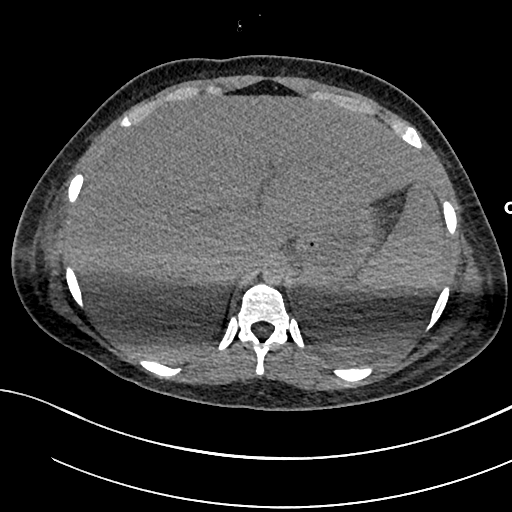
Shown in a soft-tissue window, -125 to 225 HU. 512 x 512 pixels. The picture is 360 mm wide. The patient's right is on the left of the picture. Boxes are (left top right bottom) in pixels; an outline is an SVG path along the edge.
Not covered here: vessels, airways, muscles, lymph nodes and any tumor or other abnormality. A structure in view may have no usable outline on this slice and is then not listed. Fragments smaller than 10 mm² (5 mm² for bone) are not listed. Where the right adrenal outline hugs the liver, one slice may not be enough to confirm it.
Axial CT, 15 y, female.
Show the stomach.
Outline M366 209L371 214L375 247L358 272L346 282H300L293 275L289 265V249L294 240L305 230Z.
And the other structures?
- Liver: outline M226 96L301 98L371 118L419 153L434 169L439 182L432 185L418 178L411 179L358 209L302 229L250 266L235 283L215 339L207 355L198 363L169 365L129 356L97 329L86 311L78 280L64 254L68 222L86 178L123 134L163 106Z
- Spinal canal: (251 321 273 337)
- Spleen: outline M415 180L428 186L446 231L445 272L429 319L414 345L393 363L383 367L330 365L310 348L286 291L300 286L350 282L391 235Z
- Skeleton: outline M68 268L73 272L75 276L80 291L81 304L76 301L68 286L66 279V272Z; (68 175 83 201); outline M156 100L160 103V105L137 124L126 126L122 123V120L125 116H128L132 112L137 111L145 105Z; outline M143 361L155 362L172 369L178 368L179 370L173 375L164 376L154 373L145 368L141 363Z; (165 88 197 101); (208 86 221 95); outline M261 284L276 290L280 294L288 317L287 323L289 324L293 319L295 321L303 345L297 344L288 327L285 330L286 339L284 342L273 341L268 345L263 357V372L259 374L256 372L258 362L254 348L255 344L250 339L243 341L239 337L242 329L239 325L231 341L223 349H220L219 345L231 319L234 318L237 322L239 321L238 315L246 292Z with a hole M257 321H266L274 326L270 336L261 344L251 331V325Z; outline M314 92H325L335 96L344 97L350 100L365 103L370 105L374 111L372 113H364L337 106L333 103H326L322 100L314 101L310 96Z; (335 368 370 381); outline M394 121H398L401 124L412 128L417 134L421 146L416 147L405 141L392 127V122Z; outline M445 288H447L448 290L445 305L437 319L430 327H428L432 318V312L434 310L440 294Z; (443 202 456 232)
- Outer skin contour: outline M248 54L309 58L362 70L406 94L441 131L477 195L495 237L510 286L509 299L497 332L470 361L420 389L362 405L313 411L216 407L139 387L63 345L41 329L28 314L12 276V245L30 194L66 143L107 98L155 66L186 58H231Z